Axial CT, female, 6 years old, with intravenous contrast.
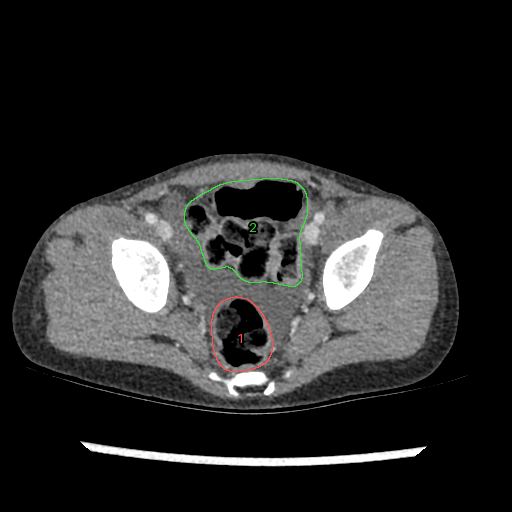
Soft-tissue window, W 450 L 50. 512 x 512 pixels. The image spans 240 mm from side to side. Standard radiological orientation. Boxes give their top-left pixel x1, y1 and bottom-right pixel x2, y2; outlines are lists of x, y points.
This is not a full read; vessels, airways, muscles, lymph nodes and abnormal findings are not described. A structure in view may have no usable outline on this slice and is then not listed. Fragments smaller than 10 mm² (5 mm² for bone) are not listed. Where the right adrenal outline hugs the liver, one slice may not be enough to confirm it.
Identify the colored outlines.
1: rectum
2: large bowel
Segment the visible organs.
| Organ or tissue | Where |
|---|---|
| Large bowel | outline [262, 178, 295, 181, 306, 193, 307, 215, 299, 234, 302, 278, 295, 286, 248, 282, 227, 266, 209, 268, 198, 242, 184, 222, 187, 204, 200, 194, 226, 182]; area 23.0 cm² |
| Rectum | outline [235, 296, 247, 298, 260, 310, 272, 338, 272, 350, 268, 360, 258, 367, 244, 371, 224, 369, 217, 361, 212, 346, 212, 314, 221, 301]; area 8.3 cm² |
| Bone | outline [119, 238, 147, 242, 165, 260, 169, 272, 169, 284, 165, 303, 157, 311, 141, 309, 128, 298, 122, 289, 112, 266, 112, 244]; x1=227 y1=372 x2=265 y2=393; outline [369, 230, 377, 230, 382, 234, 371, 278, 363, 290, 351, 301, 338, 309, 332, 309, 328, 306, 324, 294, 323, 273, 325, 264, 337, 248] |
| Body surface (skin) | outline [235, 153, 281, 155, 341, 172, 405, 199, 431, 221, 443, 240, 453, 268, 458, 320, 449, 350, 430, 374, 402, 387, 307, 405, 275, 409, 219, 409, 98, 385, 45, 368, 26, 356, 13, 328, 16, 292, 34, 247, 58, 217, 81, 202, 179, 164] |